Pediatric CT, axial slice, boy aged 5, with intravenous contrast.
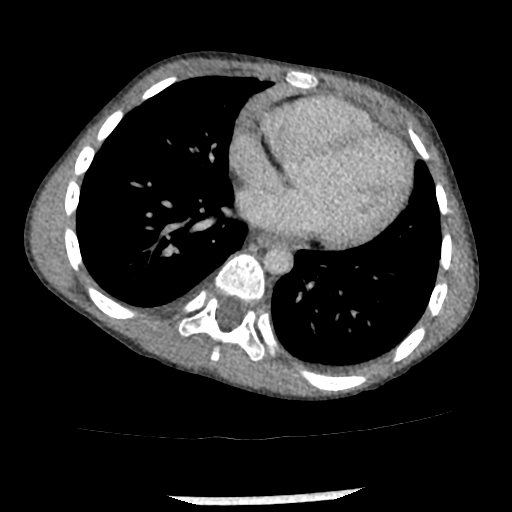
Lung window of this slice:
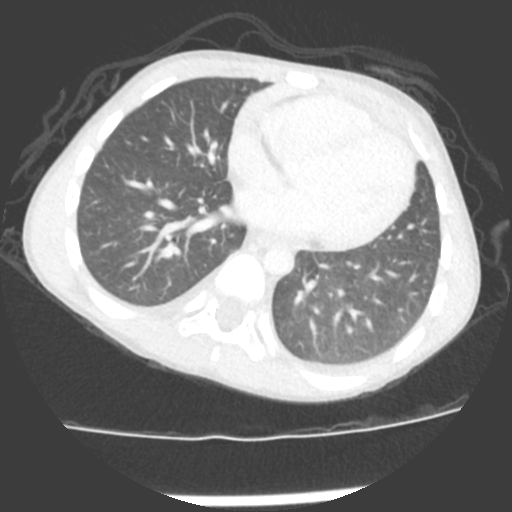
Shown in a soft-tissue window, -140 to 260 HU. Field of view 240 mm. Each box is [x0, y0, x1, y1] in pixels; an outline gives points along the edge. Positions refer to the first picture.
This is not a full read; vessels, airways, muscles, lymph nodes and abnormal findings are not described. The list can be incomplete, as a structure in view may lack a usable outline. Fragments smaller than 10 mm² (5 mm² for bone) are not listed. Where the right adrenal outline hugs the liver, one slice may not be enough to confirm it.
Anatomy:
Vertebral canal: [216, 298, 243, 328]
Heart: outline 316,93 336,96 361,108 398,136 413,157 411,187 401,209 374,236 350,247 314,247 258,228 242,216 234,194 230,144 237,128 278,102
Thymus: outline 280,85 299,88 306,92 298,95 285,97 275,101 258,110 243,121 239,123 236,122 245,105 253,97 269,88; outline 369,107 379,110 393,118 403,130 405,136 399,134 377,118 368,109
Esophagus: [256, 233, 283, 247]
Left lung: outline 418,161 425,164 433,181 441,234 437,272 423,312 392,347 363,361 332,364 305,361 293,355 282,344 274,328 272,293 276,283 292,270 294,256 299,250 348,250 370,242 383,232 408,205 with a hole 311,279 316,284 306,292 303,281
Bone: [65, 181, 79, 214]; [65, 229, 80, 269]; [75, 146, 93, 174]; outline 90,288 98,291 107,298 130,311 133,315 131,317 126,318 114,318 108,315 102,311 93,301 89,292; [97, 111, 121, 140]; [143, 77, 175, 98]; outline 213,298 217,304 214,318 219,330 223,333 228,333 238,327 246,315 250,311 253,312 255,316 253,328 259,343 263,347 263,355 259,359 252,359 236,342 225,342 221,339 214,338 206,332 190,333 187,335 180,332 179,328 181,322 185,319 192,318 201,312; [186, 292, 205, 311]; [211, 349, 219, 360]; [216, 254, 263, 299]; [258, 314, 275, 353]; [286, 70, 316, 87]; outline 304,371 332,377 361,376 364,378 364,381 355,386 341,390 325,390 313,385 303,375 302,372; outline 420,328 423,329 424,333 419,343 405,357 395,361 394,358 396,355 396,351 401,343 410,334; [409, 130, 428, 158]; [429, 284, 447, 315]; [436, 185, 448, 213]; [441, 235, 452, 269]
Body surface (skin): outline 200,51 244,54 358,74 394,88 425,112 449,160 473,233 478,262 474,305 464,324 447,342 402,374 367,391 328,400 281,399 239,389 146,357 70,307 40,280 26,254 24,230 32,199 48,171 88,122 135,76 164,59